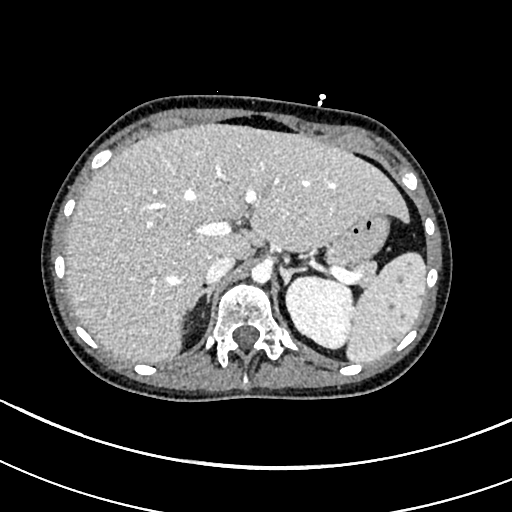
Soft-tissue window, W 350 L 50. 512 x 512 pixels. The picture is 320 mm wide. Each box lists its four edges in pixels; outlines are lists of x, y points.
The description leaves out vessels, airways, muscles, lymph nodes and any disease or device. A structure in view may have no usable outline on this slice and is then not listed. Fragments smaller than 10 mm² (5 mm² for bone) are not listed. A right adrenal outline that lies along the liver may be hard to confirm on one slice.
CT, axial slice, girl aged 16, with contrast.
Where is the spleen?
Outline (408, 252) (418, 253) (425, 265) (423, 295) (413, 324) (400, 341) (381, 355) (367, 361) (349, 359) (346, 349) (359, 298) (386, 265).
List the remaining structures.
- Spinal canal: outline (241, 325) (252, 325) (259, 332) (256, 341) (249, 347) (243, 347) (238, 345) (232, 336) (234, 329)
- Liver: outline (203, 124) (245, 126) (296, 134) (343, 149) (376, 167) (389, 179) (405, 203) (409, 220) (405, 222) (388, 213) (370, 213) (319, 247) (291, 251) (266, 244) (246, 258) (227, 255) (216, 258) (185, 307) (180, 324) (179, 351) (160, 362) (129, 361) (94, 339) (70, 303) (64, 269) (70, 219) (86, 186) (122, 149) (154, 134)
- Stomach: outline (376, 215) (385, 216) (389, 219) (389, 231) (385, 242) (374, 255) (362, 261) (343, 265) (335, 265) (323, 260) (324, 252) (332, 242) (361, 220)
- Pancreas: outline (368, 260) (374, 260) (377, 263) (377, 267) (371, 282) (366, 287) (362, 287) (359, 284) (359, 282) (363, 274) (361, 272) (354, 271) (353, 268) (356, 264)
- Right adrenal gland: outline (210, 285) (214, 287) (211, 292) (209, 302) (206, 306) (204, 316) (203, 318) (201, 318) (207, 300) (206, 292) (204, 292) (198, 298) (192, 310) (188, 311) (188, 307) (194, 295) (199, 290) (206, 288)
- Left adrenal gland: outline (280, 263) (284, 268) (308, 267) (308, 269) (305, 271) (294, 272) (291, 275) (287, 284) (283, 285) (284, 281) (279, 273)
- Left kidney: outline (302, 276) (319, 276) (343, 284) (350, 289) (351, 318) (345, 342) (341, 346) (325, 347) (302, 334) (294, 325) (286, 307) (285, 294) (289, 285)
- Skeleton: left=55, top=256, right=64, bottom=277; left=64, top=199, right=74, bottom=216; left=76, top=327, right=96, bottom=347; left=92, top=150, right=111, bottom=168; left=135, top=364, right=155, bottom=375; outline (240, 285) (258, 288) (266, 295) (273, 320) (280, 327) (285, 325) (296, 349) (284, 345) (279, 339) (282, 350) (273, 359) (263, 348) (254, 347) (260, 336) (259, 330) (251, 324) (239, 325) (232, 332) (232, 339) (237, 347) (227, 352) (227, 364) (225, 366) (221, 364) (218, 358) (218, 341) (214, 340) (207, 347) (207, 337) (216, 327) (222, 297); left=340, top=364, right=361, bottom=375; left=397, top=331, right=416, bottom=350; left=402, top=173, right=416, bottom=189; left=425, top=218, right=434, bottom=234; left=427, top=269, right=437, bottom=286
- Outer skin contour: outline (180, 94) (257, 96) (356, 112) (388, 128) (417, 161) (433, 187) (447, 223) (451, 243) (451, 284) (435, 334) (419, 358) (402, 375) (369, 393) (336, 399) (246, 397) (220, 401) (168, 401) (133, 393) (103, 381) (70, 350) (50, 311) (40, 267) (42, 238) (52, 203) (82, 153) (113, 122) (145, 102)